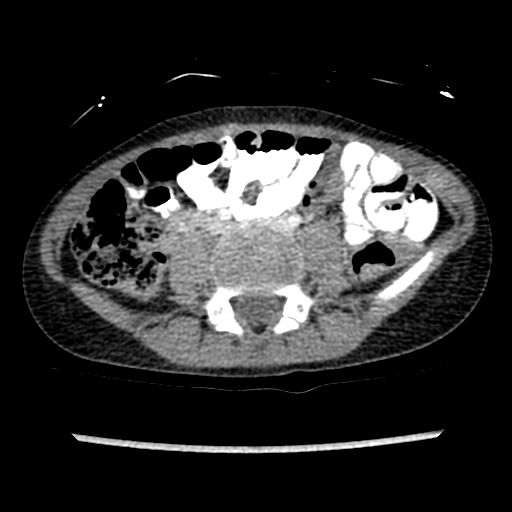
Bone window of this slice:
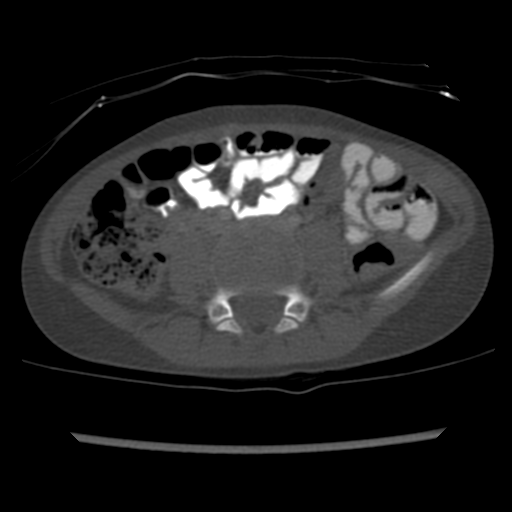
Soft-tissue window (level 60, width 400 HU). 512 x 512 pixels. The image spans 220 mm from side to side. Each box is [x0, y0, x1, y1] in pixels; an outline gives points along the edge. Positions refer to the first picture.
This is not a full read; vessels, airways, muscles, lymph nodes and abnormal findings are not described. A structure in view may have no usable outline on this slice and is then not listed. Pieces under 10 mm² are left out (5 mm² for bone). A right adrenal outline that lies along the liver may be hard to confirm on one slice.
CT, axial slice, 4-year-old female, IV and oral contrast given.
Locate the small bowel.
Outline 252,128 296,130 324,135 332,140 305,187 302,204 288,205 278,215 247,219 236,219 228,212 203,211 170,220 143,207 128,193 123,168 139,153 167,144; outline 350,142 360,142 386,154 428,185 435,196 437,216 427,237 415,238 399,228 392,228 356,245 348,240 342,215 346,184 342,156 343,148.
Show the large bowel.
Outline 110,176 117,176 123,181 132,204 157,212 165,222 159,243 169,258 168,272 161,292 149,302 136,301 90,284 76,269 70,254 68,235 74,222 93,190; outline 334,143 338,143 340,146 339,170 342,178 340,195 338,199 325,211 315,214 305,214 299,209 299,207 305,201 309,183 320,170 326,152; outline 387,232 401,234 410,243 413,249 412,256 399,269 371,283 366,285 355,283 349,271 349,254 374,237.
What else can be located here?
Bone: outline 241,286 241,292 231,296 228,299 228,302 234,314 234,319 242,330 241,334 225,330 217,330 215,328 215,325 210,321 208,311 205,306 212,298 218,287 235,289; outline 293,284 296,284 299,287 299,289 312,301 312,303 308,308 305,319 302,322 299,322 296,328 283,331 281,333 277,333 274,330 274,328 283,316 283,308 287,298 284,295 275,293 274,290 283,286; outline 430,251 433,253 431,261 427,267 410,284 393,297 387,299 378,297 378,295 382,291 402,276
Body surface (skin): outline 232,105 294,105 325,110 417,143 460,169 481,197 492,237 487,282 466,318 437,341 404,355 341,370 254,380 190,377 109,366 77,357 51,340 28,307 22,277 28,238 47,203 85,166 148,128 189,112